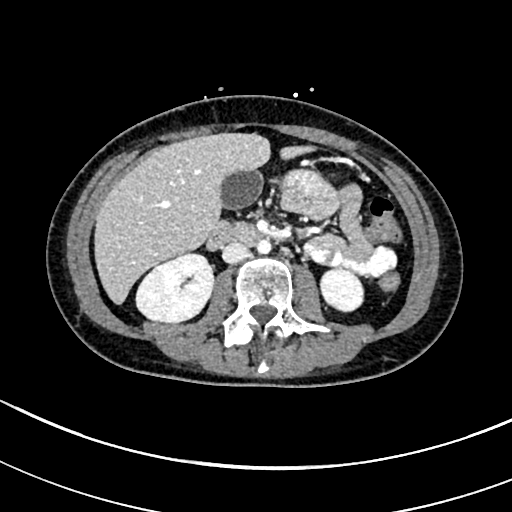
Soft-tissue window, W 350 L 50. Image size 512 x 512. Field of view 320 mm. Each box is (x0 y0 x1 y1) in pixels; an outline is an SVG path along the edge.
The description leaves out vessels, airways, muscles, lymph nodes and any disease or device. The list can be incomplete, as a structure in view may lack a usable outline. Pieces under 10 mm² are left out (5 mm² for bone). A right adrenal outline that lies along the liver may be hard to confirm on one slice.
CT, axial slice, female aged 16, with contrast.
On this slice:
[{"structure": "liver", "location": ["outline M220 133L263 136L270 146L267 161L260 166L235 167L223 173L216 187L219 216L202 243L149 267L130 286L123 301L115 303L102 284L94 253L95 224L104 198L124 175L161 148L181 140Z", "(280 146 315 158)"]},
{"structure": "gallbladder", "location": ["(218 168 263 209)"]},
{"structure": "pancreas", "location": ["(234 221 249 234)"]},
{"structure": "duodenum", "location": ["outline M222 219L227 220L232 225L233 231L240 236H244L250 230V223L261 232L265 236V238L260 240L254 246L245 245L239 241H228L215 250L209 251L206 248L207 240L216 224Z"]},
{"structure": "small intestine", "location": ["outline M294 168L321 172L337 189L356 182L363 195L357 216L363 235L374 246L384 245L394 251L397 257L395 267L370 278L346 268L311 260L303 249L308 239L323 232L344 239L346 236L339 226L337 210L319 222L280 207L278 186L283 176Z"]},
{"structure": "large intestine", "location": ["(364 194 403 244)", "(376 270 400 295)"]},
{"structure": "right kidney", "location": ["outline M192 253L202 255L213 273V288L205 305L196 315L179 322L165 323L146 317L135 303L136 290L142 279L158 264Z"]},
{"structure": "left kidney", "location": ["(320 268 363 311)"]},
{"structure": "bones", "location": ["outline M264 258L280 262L288 269L292 289L291 308L294 313L305 322L323 326L328 331L309 330L303 333L293 331L286 336H280L277 332H281L282 329L278 325L266 327L277 313V308L267 302L250 307L249 313L256 323L247 325L252 331L247 342L234 343L228 347L224 344L223 323L238 307L236 284L240 269L253 260Z", "(258 362 268 373)"]},
{"structure": "skin surface", "location": ["outline M242 94L310 102L366 126L398 148L441 195L461 243V291L441 334L406 365L371 379L324 387L205 385L146 375L115 365L93 351L62 316L48 281L46 240L54 211L74 177L103 146L147 118L205 98Z"]}]